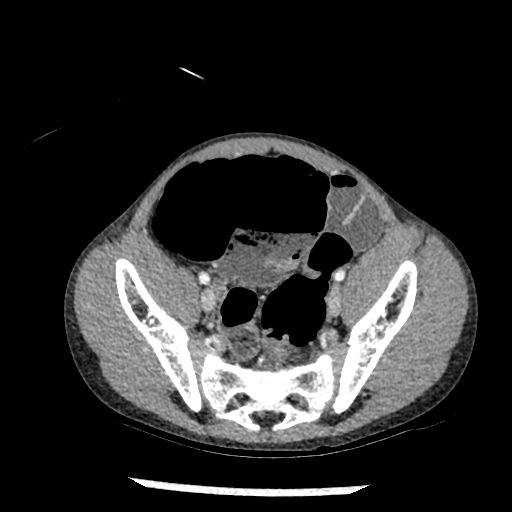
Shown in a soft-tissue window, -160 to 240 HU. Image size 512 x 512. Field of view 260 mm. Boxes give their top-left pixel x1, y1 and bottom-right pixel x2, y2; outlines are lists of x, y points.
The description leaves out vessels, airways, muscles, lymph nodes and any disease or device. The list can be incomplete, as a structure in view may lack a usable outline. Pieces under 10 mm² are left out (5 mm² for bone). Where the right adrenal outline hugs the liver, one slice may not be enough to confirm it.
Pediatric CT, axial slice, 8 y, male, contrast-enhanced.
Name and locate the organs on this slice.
[{"structure": "large bowel", "location": ["outline [241, 153, 287, 154, 326, 173, 330, 192, 323, 231, 341, 234, 353, 248, 352, 259, 337, 269, 331, 278, 327, 312, 314, 342, 301, 348, 284, 343, 266, 347, 262, 342, 259, 352, 247, 360, 233, 356, 224, 342, 218, 328, 219, 308, 214, 288, 216, 280, 230, 286, 242, 285, 226, 279, 209, 265, 186, 261, 169, 253, 159, 243, 151, 224, 154, 200, 167, 178, 179, 167, 197, 159] with a hole [284, 268, 291, 273, 265, 296, 260, 307, 259, 328, 256, 321, 259, 298, 254, 288, 272, 285]"]},
{"structure": "rectum", "location": ["outline [274, 345, 282, 345, 294, 348, 298, 350, 300, 354, 299, 356, 287, 361, 273, 361, 268, 357, 267, 351, 271, 346]"]},
{"structure": "small bowel", "location": ["outline [332, 172, 346, 172, 355, 176, 379, 207, 382, 228, 375, 242, 365, 249, 357, 251, 343, 233, 329, 227, 333, 186, 330, 174]"]},
{"structure": "bone", "location": ["outline [119, 259, 125, 259, 133, 266, 155, 303, 185, 330, 188, 338, 187, 349, 201, 401, 197, 411, 185, 402, 153, 348, 122, 307, 116, 284, 116, 262]", "outline [208, 354, 245, 370, 272, 373, 306, 366, 315, 363, 320, 356, 327, 355, 332, 360, 331, 397, 318, 411, 318, 417, 283, 429, 274, 429, 274, 426, 284, 420, 284, 411, 254, 409, 248, 417, 259, 428, 251, 430, 231, 419, 218, 416, 218, 411, 205, 396, 201, 367] with a hole [239, 389, 248, 390, 253, 401, 243, 412, 231, 414, 224, 408, 223, 402, 228, 395] with a hole [292, 389, 302, 390, 310, 397, 311, 404, 307, 410, 299, 412, 285, 406, 283, 397]", "outline [405, 261, 412, 262, 416, 267, 416, 292, 412, 310, 384, 348, 351, 403, 338, 413, 333, 404, 339, 393, 339, 379, 350, 347, 348, 342, 352, 328, 381, 297]"]},
{"structure": "body surface (skin)", "location": ["outline [251, 132, 298, 138, 336, 154, 442, 232, 464, 257, 477, 298, 473, 348, 452, 390, 418, 418, 383, 433, 335, 447, 299, 452, 241, 451, 196, 443, 128, 419, 105, 405, 80, 375, 66, 336, 64, 298, 70, 272, 81, 252, 188, 151, 214, 138]"]}]